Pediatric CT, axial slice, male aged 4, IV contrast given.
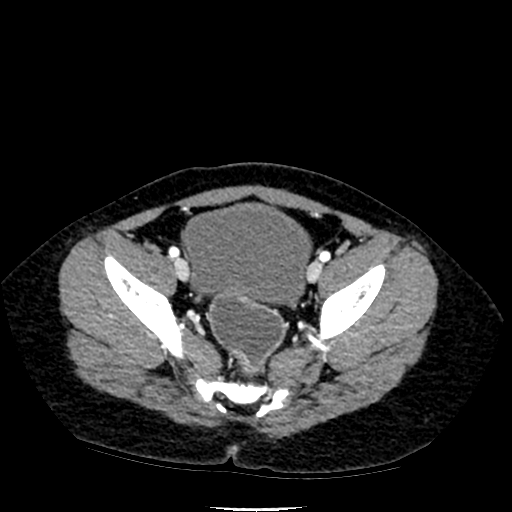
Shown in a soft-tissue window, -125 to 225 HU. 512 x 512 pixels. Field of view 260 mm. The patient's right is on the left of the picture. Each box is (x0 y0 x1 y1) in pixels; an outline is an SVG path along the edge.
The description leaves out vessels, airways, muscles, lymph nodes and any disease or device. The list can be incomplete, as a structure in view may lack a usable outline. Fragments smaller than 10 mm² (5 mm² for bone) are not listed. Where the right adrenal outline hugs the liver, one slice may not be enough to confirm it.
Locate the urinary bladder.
Outline M240 203H257L276 209L291 218L306 234L309 251L304 266L303 289L294 301L276 303L233 290L201 293L193 287L192 264L183 242L186 226L201 214Z.
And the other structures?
- Rectum: outline M223 292L239 294L271 309L285 324V334L281 342L254 374L243 371L235 357L218 341L210 326V305L214 298Z
- Bones: outline M108 256L112 257L135 278L166 298L176 324L178 326L183 325L180 329L181 356L173 354L166 347H162V341L121 300L105 271L104 262Z; outline M199 379L203 380L206 383L222 382L226 384H237L239 386L243 385L246 387L249 385L254 387H265L266 389L255 400L250 402L241 403L234 401L219 390H215L212 393L211 398L206 401L196 387V382Z; (218 405 224 411); (256 390 287 416); outline M377 265L383 266L384 278L368 308L341 333L321 339L320 342L327 349L324 350L316 346L309 337L311 336L317 340L320 339V318L324 302L332 294L353 283Z
- Skin surface: outline M243 161L281 163L313 170L369 194L420 227L456 259L493 300L499 313V330L478 380L446 425L417 451L377 467L313 474L158 461L83 440L64 424L38 389L14 338L1 299V280L68 224L156 178L188 167Z